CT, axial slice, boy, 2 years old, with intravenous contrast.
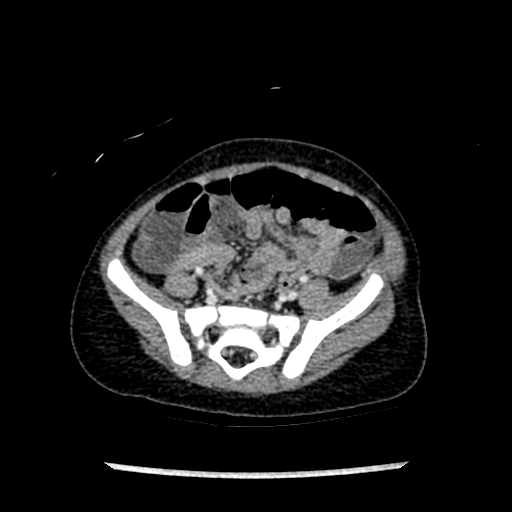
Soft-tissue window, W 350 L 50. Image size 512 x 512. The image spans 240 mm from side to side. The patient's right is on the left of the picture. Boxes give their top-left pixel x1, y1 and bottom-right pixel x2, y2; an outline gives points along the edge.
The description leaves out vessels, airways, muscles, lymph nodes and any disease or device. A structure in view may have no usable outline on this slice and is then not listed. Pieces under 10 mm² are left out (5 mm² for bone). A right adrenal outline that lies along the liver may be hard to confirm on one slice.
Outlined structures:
[{"structure": "small bowel", "location": ["outline [272, 166, 293, 170, 363, 200, 379, 223, 377, 243, 356, 232, 329, 230, 315, 241, 305, 259, 286, 261, 262, 293, 232, 299, 223, 299, 212, 289, 202, 265, 170, 273, 151, 273, 136, 265, 132, 254, 140, 223, 165, 194, 192, 180]"]},
{"structure": "large bowel", "location": ["outline [291, 261, 300, 264, 304, 268, 303, 273, 292, 286, 283, 291, 279, 291, 278, 276, 286, 264]", "outline [334, 232, 356, 234, 372, 243, 375, 248, 369, 260, 357, 272, 341, 281, 315, 273, 308, 263, 310, 255, 317, 248, 322, 238]"]},
{"structure": "bone", "location": ["outline [113, 260, 119, 261, 135, 286, 148, 298, 162, 307, 177, 313, 179, 332, 187, 343, 191, 355, 189, 363, 181, 365, 173, 360, 165, 334, 159, 322, 148, 310, 125, 293, 108, 276, 108, 266]", "outline [207, 306, 213, 306, 216, 309, 221, 306, 228, 306, 258, 310, 267, 314, 265, 324, 258, 326, 249, 325, 246, 323, 223, 325, 219, 320, 220, 313, 218, 312, 215, 320, 206, 324, 200, 334, 197, 336, 193, 333, 189, 323, 186, 320, 185, 312, 188, 309]", "outline [272, 316, 292, 316, 299, 321, 297, 330, 288, 344, 281, 347, 281, 355, 273, 363, 256, 367, 237, 379, 231, 377, 218, 362, 209, 356, 211, 347, 228, 330, 234, 328, 253, 331, 265, 348, 278, 346, 280, 344, 280, 332, 274, 324, 269, 322] with a hole [229, 344, 250, 347, 258, 354, 258, 357, 254, 362, 242, 368, 233, 368, 220, 355, 220, 350]", "outline [372, 274, 379, 276, 382, 285, 370, 303, 356, 316, 324, 336, 309, 356, 303, 370, 292, 378, 287, 377, 283, 372, 284, 365, 291, 352, 301, 342, 308, 322, 310, 320, 321, 321, 339, 311, 361, 291]"]},
{"structure": "body surface (skin)", "location": ["outline [244, 137, 300, 140, 333, 150, 368, 173, 403, 216, 419, 256, 421, 301, 427, 334, 423, 369, 403, 394, 381, 403, 324, 414, 231, 417, 120, 395, 98, 384, 80, 364, 70, 335, 72, 302, 86, 262, 102, 233, 128, 204, 185, 160, 214, 144]"]}]